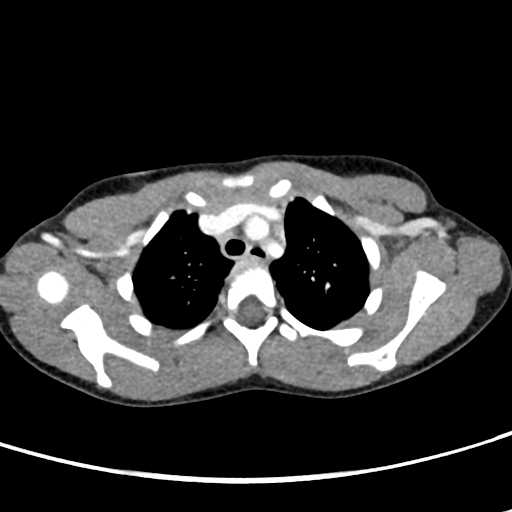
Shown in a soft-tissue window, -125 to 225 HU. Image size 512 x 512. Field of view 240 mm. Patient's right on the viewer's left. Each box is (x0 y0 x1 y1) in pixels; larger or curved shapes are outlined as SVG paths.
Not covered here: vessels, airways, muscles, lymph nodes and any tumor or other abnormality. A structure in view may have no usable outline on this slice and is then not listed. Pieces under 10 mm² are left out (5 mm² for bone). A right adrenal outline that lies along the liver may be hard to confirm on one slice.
Axial CT, female, 3 years old, contrast given.
Structures:
| Label | Position |
|---|---|
| Right lung | outline M179 211L188 216L194 215L198 230L211 238L219 253L231 263L209 313L196 324L181 328L156 323L147 316L133 279L145 248L171 216Z |
| Thymus | outline M246 190L260 191L266 193L273 198H280L283 201V205L279 208L257 202H237L229 205L222 212L217 214H205L201 212L202 208L205 207L208 204V202L216 196Z |
| Esophagus | (249 245 265 259) |
| Left lung | outline M298 197L342 221L359 240L369 266V292L362 307L328 329H315L297 319L286 307L270 273L272 262L285 251L286 209Z |
| Skeleton | outline M49 272L57 273L64 279L67 284V289L64 296L57 302L48 301L40 295L38 290L39 280Z; outline M83 305H87L98 316L105 334L110 339L153 359L158 363V368L154 370L115 353L104 352L102 355L103 371L111 384L109 386L101 385L97 380V372L94 366L79 348L75 332L61 325L68 315Z; (117 274 132 300); (130 315 150 335); (143 212 167 244); (177 324 206 343); (186 192 205 205); (224 176 252 185); outline M270 317H274L277 320V322L259 345L256 352V363L253 365L249 361V353L247 348L224 325V321L229 318L234 320L242 327L249 330H256L262 327Z; outline M255 268H260L268 274L272 283L275 303L272 306H267L254 293H249L241 299L233 309H230L228 307L227 300L228 292L232 287V284L238 276L249 269Z; (270 180 290 197); outline M282 310H285L299 322L313 330L326 332L331 330L357 328L361 331V334L353 343L349 345H340L335 343L328 337L321 335H301L297 330L295 331V338L291 340L283 335L280 331V327L283 324L293 330L295 328L283 317Z; (312 196 333 214); outline M419 271L437 278L445 285V288L425 309L397 347L394 354L395 364L386 370H380L368 363L350 365L348 363L350 356L357 353L372 352L381 348L395 338L405 327L409 314L410 299Z; (362 238 379 268); (365 288 381 313) |
| Outer skin contour | outline M269 154H362L391 160L409 168L444 204L487 231L510 252V302L467 344L429 369L374 391L335 399L246 391L167 407L123 406L97 399L48 376L1 340V252L81 190L104 178L127 172Z |